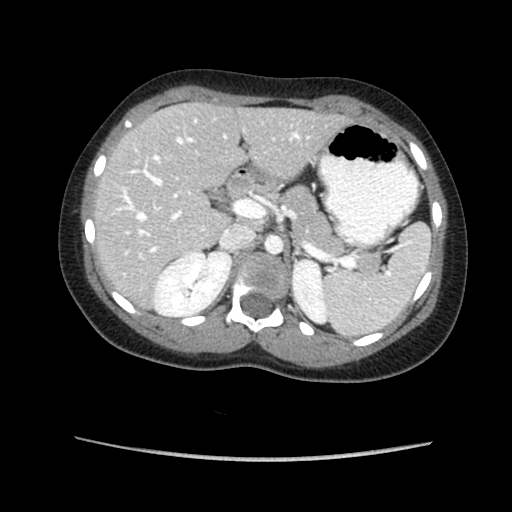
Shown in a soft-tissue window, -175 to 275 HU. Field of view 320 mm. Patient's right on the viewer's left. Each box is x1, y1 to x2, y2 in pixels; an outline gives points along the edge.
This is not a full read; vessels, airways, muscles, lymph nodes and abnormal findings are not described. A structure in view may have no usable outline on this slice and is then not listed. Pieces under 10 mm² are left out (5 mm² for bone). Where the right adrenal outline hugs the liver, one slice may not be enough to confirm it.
Axial CT image, 10-year-old female, IV and oral contrast given.
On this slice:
- Vertebral canal: outline [252, 293, 261, 293, 269, 298, 271, 302, 271, 308, 266, 314, 261, 316, 253, 316, 245, 311, 243, 307, 243, 301, 246, 296]
- Liver: outline [182, 102, 306, 110, 342, 115, 350, 120, 334, 130, 302, 170, 290, 179, 274, 181, 250, 161, 244, 161, 225, 177, 221, 186, 205, 189, 211, 207, 228, 215, 230, 222, 213, 244, 184, 251, 159, 271, 153, 284, 152, 306, 145, 308, 120, 292, 100, 258, 95, 221, 98, 190, 106, 166, 124, 136, 153, 113]
- Spleen: outline [416, 222, 424, 223, 430, 230, 430, 252, 408, 301, 387, 324, 378, 329, 357, 335, 337, 332, 327, 310, 325, 277, 336, 270, 367, 276, 381, 272, 396, 250, 400, 234]
- Stomach: outline [355, 123, 369, 126, 390, 138, 412, 165, 419, 182, 417, 201, 409, 215, 383, 241, 366, 248, 349, 245, 337, 236, 323, 202, 317, 167, 320, 154, 330, 138, 340, 129]
- Pancreas: x1=236 y1=216 x2=255 y2=226; outline [260, 185, 275, 190, 280, 194, 297, 185, 306, 188, 314, 198, 317, 210, 326, 218, 332, 234, 347, 248, 346, 251, 336, 254, 327, 253, 302, 241, 294, 233, 296, 224, 294, 213, 283, 203, 277, 204, 257, 193, 256, 188]; outline [364, 252, 375, 253, 379, 255, 379, 268, 372, 274, 364, 273, 357, 266, 359, 257]
- Duodenum: outline [242, 168, 246, 168, 250, 171, 253, 180, 253, 188, 249, 192, 239, 197, 231, 198, 226, 191, 227, 181, 233, 172]
- Left adrenal: x1=291 y1=243 x2=309 y2=259
- Right kidney: outline [193, 250, 198, 250, 204, 255, 213, 251, 223, 251, 230, 255, 231, 267, 223, 287, 204, 309, 196, 313, 180, 317, 160, 315, 154, 309, 153, 303, 160, 274, 179, 256]
- Left kidney: outline [302, 259, 312, 260, 319, 266, 320, 269, 326, 309, 326, 320, 323, 323, 317, 323, 311, 320, 299, 306, 294, 296, 292, 282, 293, 269, 295, 264]
- Bone: x1=85 y1=219 x2=94 y2=242; x1=93 y1=155 x2=106 y2=176; x1=112 y1=292 x2=135 y2=313; x1=125 y1=121 x2=130 y2=126; x1=181 y1=315 x2=204 y2=326; outline [239, 277, 241, 277, 243, 283, 246, 286, 251, 287, 251, 289, 239, 297, 239, 306, 242, 312, 246, 316, 256, 321, 263, 318, 267, 318, 276, 309, 278, 309, 282, 315, 282, 322, 279, 325, 266, 326, 257, 331, 254, 331, 244, 323, 233, 320, 226, 320, 227, 315, 232, 309, 234, 290, 233, 287, 238, 281]; x1=299 y1=322 x2=313 y2=335; x1=354 y1=333 x2=382 y2=346; x1=410 y1=143 x2=426 y2=169; x1=413 y1=272 x2=431 y2=299; x1=432 y1=202 x2=442 y2=226
- Body surface (skin): outline [189, 68, 280, 78, 351, 78, 389, 92, 421, 121, 453, 178, 467, 234, 467, 273, 461, 307, 450, 333, 432, 355, 415, 367, 384, 379, 328, 383, 293, 379, 253, 367, 216, 370, 173, 367, 117, 348, 91, 325, 70, 294, 60, 267, 58, 226, 66, 184, 92, 136, 130, 93, 157, 76]